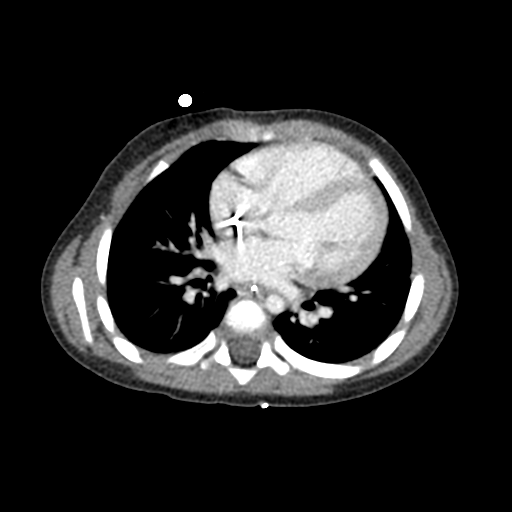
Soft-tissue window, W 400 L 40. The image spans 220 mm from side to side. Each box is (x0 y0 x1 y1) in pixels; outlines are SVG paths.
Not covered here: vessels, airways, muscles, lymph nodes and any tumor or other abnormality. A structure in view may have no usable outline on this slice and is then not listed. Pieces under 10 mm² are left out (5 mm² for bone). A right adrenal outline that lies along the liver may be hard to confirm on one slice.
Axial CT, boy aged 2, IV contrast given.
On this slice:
The right lung is at outline M204 142H235L251 146L223 166L209 184L208 228L197 223L196 213L191 210L185 222L189 229L185 247L177 246L166 236V243L157 238L148 248L191 256L197 261L183 275L170 273L165 279L154 281L171 286L174 290L172 297L179 292L182 302L200 311L206 300L212 298L215 303L221 294H226L225 308L217 324L196 343L155 351L134 342L120 328L112 312L108 297V260L112 239L140 193L191 148Z with a hole M182 311L184 318L180 332L170 340L177 316Z. Heart at outline M289 140H320L347 153L365 169L386 208L385 229L373 260L350 280L315 289L293 302L264 283L232 281L222 275L215 258L217 235L210 212L212 182L221 172L251 150Z. Vertebral canal at (228 335 260 363). Esophagus at (242 283 269 300). Left lung: outline M391 209L401 223L409 247V288L395 324L368 351L343 361L315 359L291 347L274 326V321L281 314H285L295 326L311 333L308 344H318L320 341L314 336V331L321 321L331 320L336 311L333 302L321 303L316 298L318 293L328 291L337 298L343 295L345 302H357L362 296L374 292L359 288L353 282L382 253L390 227Z. The bone is at (72 278 91 341); (96 229 110 283); (97 296 113 331); (114 337 141 362); (150 161 167 177); outline M211 333H213L214 335L215 343L213 347L203 353L197 361L188 365L169 361L171 357L182 352H185L202 343Z; (214 342 230 365); (227 300 264 330); (229 368 255 384); (257 342 288 374); (261 132 273 140); outline M277 336L291 350L305 358L326 364L358 367L359 370L353 375L343 378H328L308 373L297 367H294L275 348L274 342Z; outline M373 159H376L381 164L397 186L408 210L410 218L409 229L404 224L384 184L370 165V162Z; (373 330 404 363); (405 275 423 321). Body surface (skin): outline M213 108H303L331 112L370 128L404 159L427 198L457 275V302L450 325L437 348L419 368L385 388L345 401L299 407H248L184 401L124 387L90 371L60 345L48 324L41 298L42 273L58 237L103 170L132 138L160 121Z.